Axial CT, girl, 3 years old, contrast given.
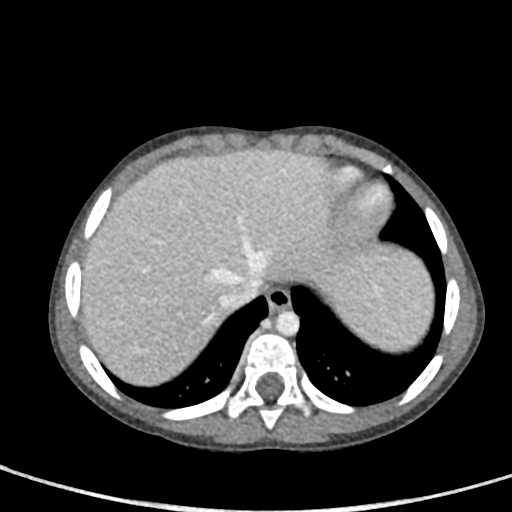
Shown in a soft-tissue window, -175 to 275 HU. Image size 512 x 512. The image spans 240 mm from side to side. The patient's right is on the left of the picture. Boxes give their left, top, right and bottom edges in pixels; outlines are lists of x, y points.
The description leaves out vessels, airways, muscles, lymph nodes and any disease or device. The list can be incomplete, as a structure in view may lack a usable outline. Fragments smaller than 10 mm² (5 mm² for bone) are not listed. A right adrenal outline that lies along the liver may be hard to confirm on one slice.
On this slice:
Spinal canal: outline (267, 373) (275, 373) (280, 375) (283, 378) (284, 382) (284, 388) (282, 392) (276, 399) (273, 400) (267, 400) (263, 398) (256, 390) (257, 380) (262, 375). Right lung: outline (260, 297) (267, 303) (267, 314) (247, 338) (228, 383) (214, 396) (183, 407) (157, 407) (130, 397) (114, 382) (113, 377) (133, 386) (149, 388) (171, 381) (194, 362) (231, 315). The left lung is at outline (389, 178) (419, 207) (439, 250) (445, 281) (441, 330) (431, 358) (402, 391) (374, 403) (351, 405) (321, 391) (302, 365) (296, 343) (301, 318) (292, 303) (292, 291) (295, 288) (308, 291) (345, 330) (380, 354) (401, 358) (423, 345) (436, 316) (436, 287) (420, 255) (384, 237) (385, 228) (397, 207). Heart at outline (347, 164) (353, 164) (371, 176) (383, 180) (391, 192) (394, 203) (389, 216) (377, 232) (375, 241) (354, 247) (342, 246) (336, 238) (335, 208) (328, 182) (328, 175) (333, 169). Esophagus: outline (276, 288) (282, 288) (286, 292) (289, 298) (290, 305) (286, 310) (282, 312) (273, 313) (270, 310) (267, 296) (270, 291). The liver is at outline (241, 149) (277, 150) (329, 160) (331, 165) (326, 182) (334, 213) (331, 225) (336, 243) (344, 249) (369, 247) (379, 242) (395, 244) (423, 260) (431, 283) (414, 291) (337, 309) (318, 287) (309, 282) (248, 275) (240, 289) (217, 296) (218, 304) (228, 311) (182, 369) (154, 384) (122, 379) (92, 345) (82, 322) (84, 264) (94, 236) (117, 197) (153, 166) (179, 156) (220, 156). The spleen is at outline (427, 286) (432, 291) (429, 321) (420, 337) (404, 349) (389, 350) (375, 345) (358, 334) (341, 315) (342, 311) (353, 306) (411, 294). Bones at outline (74, 262) (77, 263) (79, 266) (81, 278) (79, 305) (75, 315) (73, 316) (66, 300) (65, 279) (69, 267); outline (82, 346) (85, 346) (95, 356) (103, 371) (113, 385) (118, 398) (106, 391) (87, 370) (80, 355) (80, 348); outline (108, 189) (111, 192) (108, 206) (96, 228) (88, 237) (86, 237) (85, 227) (90, 213) (99, 197); outline (227, 390) (229, 390) (229, 392) (224, 404) (221, 408) (215, 411) (194, 418) (181, 420) (171, 419) (164, 415) (173, 410) (200, 404) (214, 398); outline (266, 334) (283, 338) (291, 348) (294, 356) (293, 366) (296, 370) (296, 385) (303, 402) (300, 406) (294, 403) (283, 406) (279, 404) (278, 399) (285, 389) (283, 377) (277, 371) (266, 371) (256, 380) (254, 386) (262, 403) (260, 405) (248, 405) (235, 417) (232, 417) (229, 414) (229, 403) (241, 389) (246, 379) (245, 369) (248, 365) (249, 349) (255, 339); left=260, top=408, right=281, bottom=428; outline (304, 374) (309, 382) (322, 394) (340, 404) (350, 407) (352, 411) (347, 413) (339, 413) (331, 412) (318, 407) (312, 401) (302, 386) (302, 378); outline (436, 356) (441, 356) (442, 360) (434, 376) (426, 386) (413, 398) (406, 402) (400, 403) (410, 386); outline (427, 208) (429, 208) (436, 215) (444, 229) (447, 244) (445, 252) (441, 250) (430, 227) (426, 216); outline (452, 279) (455, 281) (458, 287) (459, 305) (453, 325) (449, 332) (447, 333) (444, 325) (444, 314) (448, 283). Skin surface: outline (196, 126) (229, 126) (257, 131) (292, 126) (329, 126) (353, 132) (380, 144) (400, 158) (437, 197) (467, 251) (481, 289) (485, 315) (479, 342) (469, 362) (453, 384) (422, 415) (384, 437) (345, 449) (315, 453) (278, 450) (220, 453) (183, 447) (135, 429) (101, 409) (72, 382) (56, 356) (48, 325) (52, 280) (66, 237) (88, 197) (127, 154) (153, 138).